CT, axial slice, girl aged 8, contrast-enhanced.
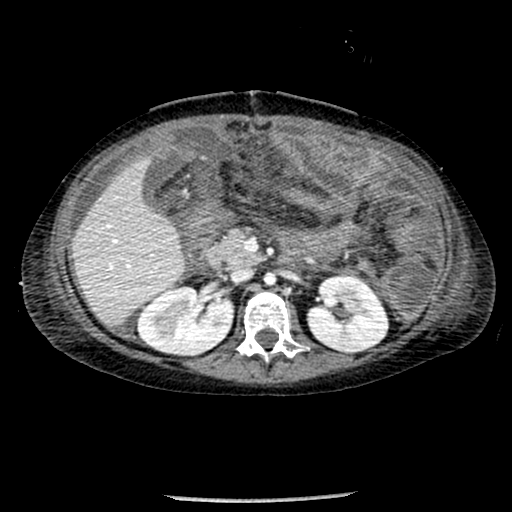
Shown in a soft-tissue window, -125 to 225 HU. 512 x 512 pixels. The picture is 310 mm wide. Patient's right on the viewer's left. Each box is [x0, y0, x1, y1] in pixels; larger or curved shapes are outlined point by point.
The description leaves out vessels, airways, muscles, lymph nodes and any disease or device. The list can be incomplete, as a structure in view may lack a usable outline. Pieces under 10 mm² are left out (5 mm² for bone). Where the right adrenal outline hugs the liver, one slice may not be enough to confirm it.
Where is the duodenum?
Outline 207,231 216,232 221,234 221,236 217,240 209,244 204,250 204,264 200,267 193,269 189,266 186,259 182,243 182,237 185,235 193,235.
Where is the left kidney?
Outline 334,276 349,276 364,282 379,300 387,316 388,328 384,337 374,345 361,351 343,352 325,345 311,332 306,315 313,305 324,307 344,321 351,317 348,308 327,299 320,293 320,284.
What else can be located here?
Spinal canal: outline 267,326 275,329 278,334 278,339 271,347 265,347 261,345 254,338 255,333 260,328
Liver: outline 154,154 143,172 141,195 146,205 165,218 173,229 182,253 182,274 177,283 143,301 116,327 110,328 97,317 84,295 74,265 72,240 80,223 108,185 132,163
Stomach: outline 205,202 209,202 218,209 230,213 235,217 235,220 220,229 206,229 194,232 186,232 185,226 187,221 196,210
Pancreas: outline 236,227 244,227 249,230 248,236 242,244 242,247 246,251 259,254 264,258 259,263 250,266 238,266 226,270 212,267 206,260 207,250 212,245 220,241 231,229
Right kidney: outline 183,286 189,286 197,293 197,320 202,317 207,305 216,298 226,298 234,305 233,319 226,335 208,350 194,355 160,351 146,343 138,332 138,318 143,309 165,291
Bones: outline 262,292 275,294 284,302 288,313 290,337 294,342 308,346 308,350 298,351 291,357 282,351 272,353 279,339 279,334 269,324 264,324 254,334 254,339 266,353 267,360 261,353 247,355 237,349 246,338 244,316 248,302
Skin surface: outline 246,90 304,96 380,120 411,139 442,169 477,222 495,272 491,315 472,341 390,377 350,389 308,395 209,395 155,389 98,371 61,352 41,333 24,305 20,281 22,255 38,217 75,163 108,133 159,104 200,94